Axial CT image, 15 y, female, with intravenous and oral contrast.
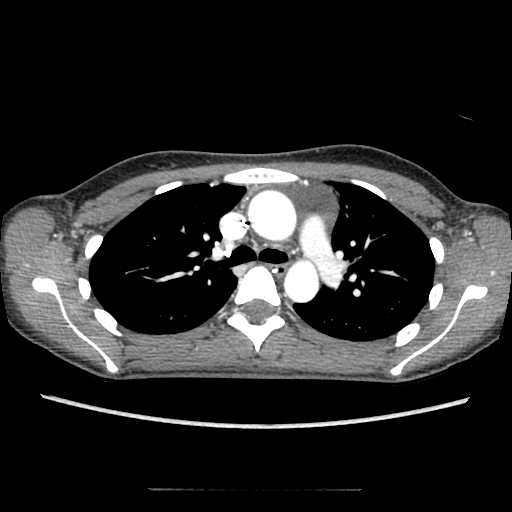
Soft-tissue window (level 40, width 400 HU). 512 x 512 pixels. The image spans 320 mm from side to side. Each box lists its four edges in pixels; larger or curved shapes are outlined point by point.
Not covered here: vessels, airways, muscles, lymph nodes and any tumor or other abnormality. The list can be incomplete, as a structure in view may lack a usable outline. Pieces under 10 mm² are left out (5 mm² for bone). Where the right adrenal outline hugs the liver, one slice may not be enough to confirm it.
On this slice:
Spinal canal: left=246, top=299, right=269, bottom=322
Right lung: outline (194, 181) (226, 182) (245, 188) (240, 202) (221, 218) (221, 239) (214, 248) (217, 256) (226, 257) (237, 270) (237, 286) (217, 314) (199, 327) (162, 336) (128, 331) (94, 299) (87, 276) (88, 263) (107, 229) (121, 216) (153, 195)
Left lung: outline (339, 184) (367, 190) (393, 207) (426, 238) (433, 257) (431, 286) (425, 302) (407, 323) (382, 337) (357, 339) (325, 333) (306, 321) (294, 307) (310, 302) (323, 288) (335, 293) (342, 284) (355, 282) (358, 274) (350, 268) (376, 239) (368, 233) (361, 253) (352, 259) (346, 257) (342, 249) (334, 247) (332, 235) (336, 222) (341, 213) (348, 217) (348, 204) (342, 198) with a hole (371, 267) (393, 269) (401, 277) (372, 273) (369, 271) with a hole (354, 287) (362, 290) (358, 298) (350, 292)
Esophagus: left=267, top=264, right=286, bottom=278
Right breast: outline (168, 151) (190, 152) (203, 158) (205, 163) (149, 171) (130, 177) (109, 189) (106, 187) (107, 182) (115, 169) (123, 162) (144, 154)
Bones: outline (35, 278) (48, 278) (55, 283) (62, 301) (65, 314) (78, 331) (88, 340) (102, 349) (104, 354) (110, 359) (116, 367) (114, 371) (108, 369) (106, 361) (102, 354) (73, 329) (67, 326) (68, 324) (64, 319) (59, 302) (56, 297) (49, 292) (37, 291) (34, 288) (32, 282); left=78, top=278, right=89, bottom=298; left=85, top=236, right=101, bottom=257; outline (97, 309) (103, 310) (114, 319) (115, 327) (118, 332) (117, 334) (106, 329) (98, 321) (95, 315) (95, 310); left=157, top=182, right=179, bottom=193; left=226, top=168, right=296, bottom=183; outline (236, 313) (239, 313) (250, 324) (256, 326) (263, 324) (271, 316) (278, 316) (282, 319) (283, 324) (280, 327) (272, 330) (265, 337) (257, 349) (253, 342) (244, 333) (228, 322) (228, 320); left=235, top=266, right=279, bottom=305; outline (357, 180) (375, 186) (383, 193) (383, 196) (380, 196) (366, 187) (356, 183) (355, 181); outline (469, 286) (483, 286) (487, 290) (482, 297) (473, 297) (466, 300) (461, 305) (455, 321) (446, 332) (425, 350) (408, 360) (403, 365) (399, 373) (394, 374) (392, 372) (392, 369) (394, 367) (412, 354) (427, 346) (445, 331) (454, 316) (464, 291); left=396, top=324, right=419, bottom=345; left=430, top=238, right=443, bottom=261; left=430, top=284, right=442, bottom=308
Skin surface: outline (334, 144) (358, 144) (391, 152) (417, 164) (456, 195) (495, 206) (510, 218) (510, 298) (497, 336) (483, 350) (438, 375) (398, 385) (297, 379) (123, 382) (94, 377) (63, 363) (24, 338) (10, 322) (1, 298) (1, 218) (18, 203) (34, 196) (68, 190) (122, 160) (148, 152) (193, 150) (262, 154)